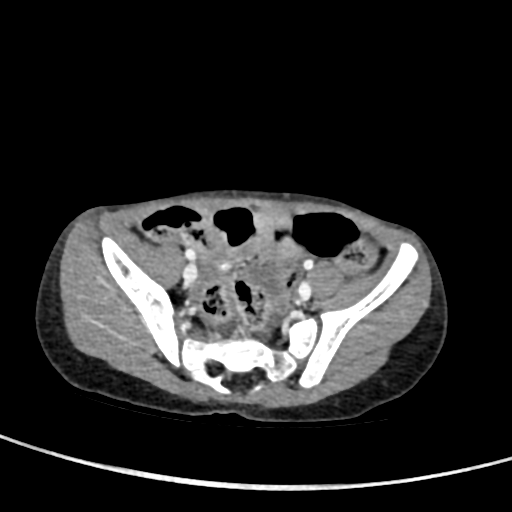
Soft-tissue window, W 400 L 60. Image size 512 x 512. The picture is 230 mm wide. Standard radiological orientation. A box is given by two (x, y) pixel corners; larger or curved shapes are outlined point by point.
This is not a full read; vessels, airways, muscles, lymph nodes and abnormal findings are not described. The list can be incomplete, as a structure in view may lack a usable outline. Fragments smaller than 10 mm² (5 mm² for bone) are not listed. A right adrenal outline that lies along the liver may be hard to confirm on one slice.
Pediatric CT, axial slice, girl aged 4, contrast given.
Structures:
| Structure | Location |
|---|---|
| Small intestine | outline (230, 205) (290, 210) (288, 220) (275, 225) (269, 232) (274, 244) (287, 239) (305, 253) (301, 278) (289, 294) (273, 296) (255, 281) (241, 275) (199, 278) (198, 254) (207, 251) (213, 242) (210, 211); about 13.5 cm² on this slice |
| Large intestine | outline (174, 204) (198, 208) (206, 215) (211, 232) (211, 240) (206, 249) (198, 249) (172, 241) (157, 241) (147, 237) (138, 229) (138, 222) (148, 212) (162, 206); outline (228, 278) (247, 280) (263, 290) (272, 299) (271, 315) (261, 328) (251, 329) (234, 316) (221, 323) (208, 322) (201, 316) (197, 302) (203, 286) (212, 280); outline (308, 210) (337, 211) (362, 227) (375, 242) (377, 249) (375, 265) (366, 273) (350, 277) (331, 261) (313, 255) (289, 238) (278, 242) (273, 240) (271, 233) (274, 228) (288, 223) (295, 212); about 19.6 cm² on this slice |
| Skeleton | outline (105, 237) (114, 241) (167, 294) (173, 310) (172, 320) (177, 338) (179, 365) (174, 365) (165, 356) (143, 321) (141, 313) (110, 273) (102, 248) (102, 241); outline (187, 339) (203, 344) (253, 340) (270, 350) (286, 352) (294, 360) (295, 367) (283, 378) (273, 381) (268, 377) (264, 367) (256, 365) (245, 371) (233, 371) (221, 361) (207, 358) (203, 362) (203, 369) (210, 378) (221, 377) (219, 383) (228, 390) (228, 393) (222, 393) (195, 379) (192, 372) (184, 365) (182, 349) (184, 341); outline (310, 318) (313, 319) (316, 323) (315, 339) (309, 352) (304, 357) (298, 358) (288, 350) (290, 347) (290, 338) (288, 331) (294, 324) (300, 322) (303, 319) (307, 320); outline (403, 243) (408, 243) (417, 252) (417, 258) (408, 274) (387, 298) (347, 331) (318, 383) (310, 387) (301, 385) (302, 374) (321, 335) (323, 325) (321, 315) (328, 311) (348, 308) (369, 294) (384, 278) |
| Outer skin contour | outline (203, 189) (307, 194) (383, 218) (415, 233) (427, 246) (437, 265) (448, 310) (445, 339) (426, 373) (408, 391) (365, 414) (350, 419) (309, 423) (260, 422) (234, 416) (192, 416) (156, 411) (82, 390) (61, 377) (41, 347) (35, 308) (44, 267) (63, 230) (77, 216) (92, 208) (159, 200) |